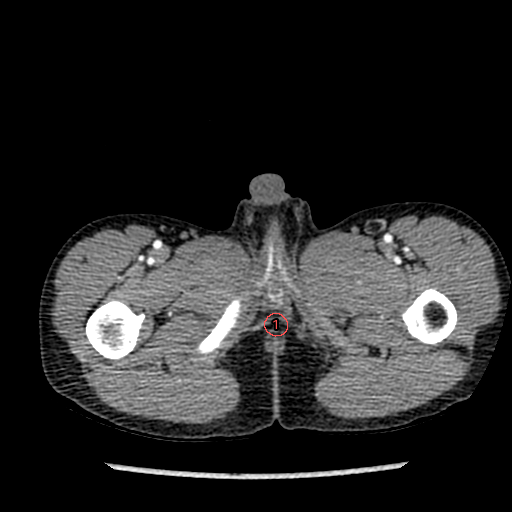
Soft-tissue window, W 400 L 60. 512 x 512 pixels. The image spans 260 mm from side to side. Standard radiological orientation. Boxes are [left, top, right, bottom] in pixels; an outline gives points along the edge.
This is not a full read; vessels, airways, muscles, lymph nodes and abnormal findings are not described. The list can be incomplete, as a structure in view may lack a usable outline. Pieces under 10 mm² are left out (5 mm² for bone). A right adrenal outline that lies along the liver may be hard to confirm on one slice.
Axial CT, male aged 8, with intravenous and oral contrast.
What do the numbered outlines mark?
1: rectum
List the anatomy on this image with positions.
- Rectum: [264, 313, 287, 336]
- Bones: [86, 301, 144, 359]; outline 234,301 236,301 239,305 237,315 234,319 234,324 219,342 219,345 217,347 215,347 211,351 203,352 200,349 201,343 217,325 226,308; [402, 289, 457, 343]
- Skin surface: outline 263,175 277,177 323,224 384,204 435,202 463,211 488,232 510,267 510,299 489,359 465,398 439,415 387,432 332,435 270,428 241,439 183,442 124,431 72,403 52,387 41,361 38,315 44,280 63,244 86,224 116,214 158,214 205,227 222,226 230,220 252,183